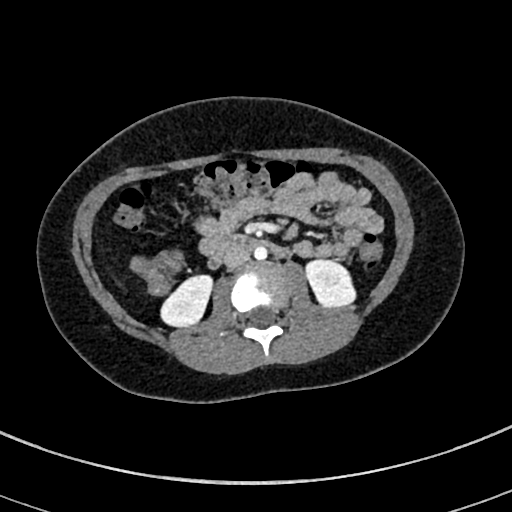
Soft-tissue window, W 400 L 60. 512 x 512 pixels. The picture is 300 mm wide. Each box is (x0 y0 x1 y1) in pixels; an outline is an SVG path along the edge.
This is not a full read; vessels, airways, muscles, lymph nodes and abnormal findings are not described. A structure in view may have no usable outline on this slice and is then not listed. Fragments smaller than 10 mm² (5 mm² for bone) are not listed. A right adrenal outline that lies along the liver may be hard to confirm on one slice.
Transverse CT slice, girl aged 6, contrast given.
Outlined structures:
- Liver: outline M106 270H109L127 288L129 291L128 293L124 292L109 277L106 273Z
- Large bowel: (111 182 155 233); (127 248 188 297); outline M233 157L309 160L312 163V170L296 173L269 196H244L218 211L192 189V178L205 163Z; (358 232 383 273); area 28.7 cm²
- Right kidney: (160 274 213 327); area 6.8 cm²
- Small bowel: outline M326 170L336 171L342 182L352 184L357 191L360 187L367 188L372 197L364 206L372 208L384 219L380 232L364 231L361 234L357 247L349 250L344 261L328 257L303 258L292 248L296 241L302 239L311 241L315 246L324 240L341 242L346 228L343 224L334 222L313 226L275 213L248 218L206 257L197 250L202 235L191 224L200 214H211L218 219L221 211L242 198L272 200V195L295 175L311 173L316 183L320 173Z; area 27.5 cm²
- Duodenum: outline M237 233L244 234L259 240H269L283 248L288 249L289 252L286 256L278 258L263 245H257L250 251H247L236 246H231L225 252L222 263L216 269H210L206 264L208 258L218 250L221 244L228 237Z; area 3.6 cm²
- Vertebral canal: (249 307 274 329)
- Left kidney: (305 258 356 308); area 6.5 cm²
- Bone: (231 274 270 311); outline M273 325H276L281 328L282 332L274 336L270 340L267 355L264 351L263 346L257 340L246 337L244 335V332L247 328L252 327L259 330H264Z
- Body surface (skin): outline M221 96L284 98L322 108L396 143L421 161L439 181L461 225L463 270L457 293L445 317L408 356L375 373L338 385L216 403H184L143 397L116 386L83 360L61 335L46 307L36 260L40 223L56 191L93 151L132 123L170 106Z